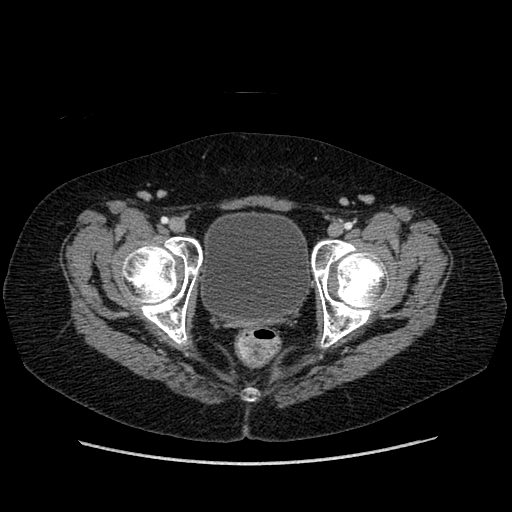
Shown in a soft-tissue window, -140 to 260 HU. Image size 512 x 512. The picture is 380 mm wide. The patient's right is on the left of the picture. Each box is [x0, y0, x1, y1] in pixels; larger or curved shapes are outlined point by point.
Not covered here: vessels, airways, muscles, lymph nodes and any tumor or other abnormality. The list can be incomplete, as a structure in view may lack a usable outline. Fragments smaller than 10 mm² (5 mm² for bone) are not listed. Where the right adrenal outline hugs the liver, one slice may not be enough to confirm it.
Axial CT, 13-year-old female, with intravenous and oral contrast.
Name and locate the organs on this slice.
The right femoral head is at outline 143,246 162,248 174,261 175,287 170,295 159,302 136,301 129,296 122,284 121,272 126,257. The urinary bladder is at outline 241,212 286,216 298,226 305,238 309,284 300,307 291,315 259,320 227,318 212,313 202,302 206,230 216,218. Rectum: [235, 326, 282, 369]. Left femoral head at [337, 253, 388, 307]. Other bones: outline 175,237 194,239 202,252 202,260 197,269 196,279 189,293 185,309 184,326 186,338 179,343 144,315 142,310 142,307 149,304 154,306 165,299 174,298 182,288 185,271 184,259 165,245 167,240; [239, 388, 260, 403]; outline 326,240 339,240 351,244 355,248 353,251 349,251 330,263 326,284 328,295 334,301 341,302 352,309 355,308 357,310 359,308 370,312 362,324 328,346 323,347 324,314 311,262 314,248 320,242. Skin surface at outline 228,132 281,134 325,142 418,180 463,207 491,248 503,288 503,318 484,367 475,375 370,425 334,435 282,443 251,439 208,443 150,433 105,417 39,380 20,354 2,297 2,283 16,242 36,206 54,189 78,176 190,140.